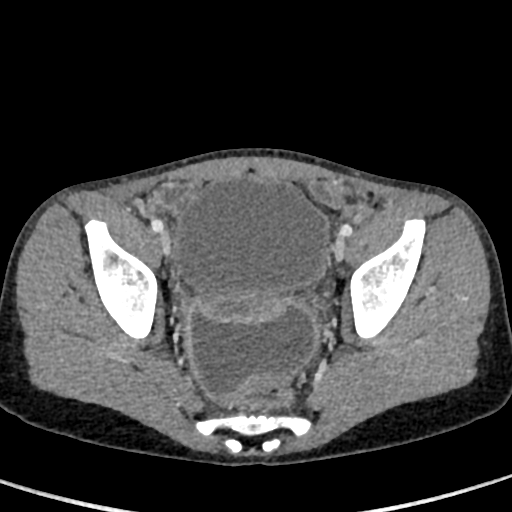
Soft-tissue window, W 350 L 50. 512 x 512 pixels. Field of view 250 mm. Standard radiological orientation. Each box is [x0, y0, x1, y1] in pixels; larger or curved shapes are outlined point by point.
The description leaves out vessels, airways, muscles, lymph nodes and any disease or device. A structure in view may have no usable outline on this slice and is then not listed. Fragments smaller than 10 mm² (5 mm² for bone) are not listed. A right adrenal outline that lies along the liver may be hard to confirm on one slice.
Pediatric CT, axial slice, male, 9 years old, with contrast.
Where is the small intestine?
At [153, 181, 200, 210]; [196, 295, 277, 315].
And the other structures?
Urinary bladder: outline 238,177 289,182 324,214 328,223 329,245 325,271 318,281 289,290 214,295 195,289 182,277 173,254 174,235 182,211 209,182
Large intestine: outline 285,300 299,301 314,314 318,327 314,353 292,380 271,374 247,375 236,386 227,407 220,406 202,389 188,360 185,321 190,306 195,302 204,312 225,318 259,317 268,315; [326, 184, 351, 196]
Rectum: [233, 376, 293, 411]
Bones: outline 92,220 104,223 110,237 124,251 144,264 155,278 153,318 149,331 143,337 128,334 102,301 96,285 86,232 86,226; [197, 416, 309, 434]; [227, 440, 240, 451]; [263, 440, 278, 450]; outline 409,220 421,220 425,227 415,272 405,297 387,323 376,334 363,337 357,332 354,322 350,291 352,276 365,262 392,246
Skin surface: outline 233,148 277,148 302,152 367,172 437,186 462,199 480,218 491,238 510,302 510,403 458,429 395,447 293,467 230,469 94,445 39,429 1,411 1,273 18,234 31,214 53,194 74,184